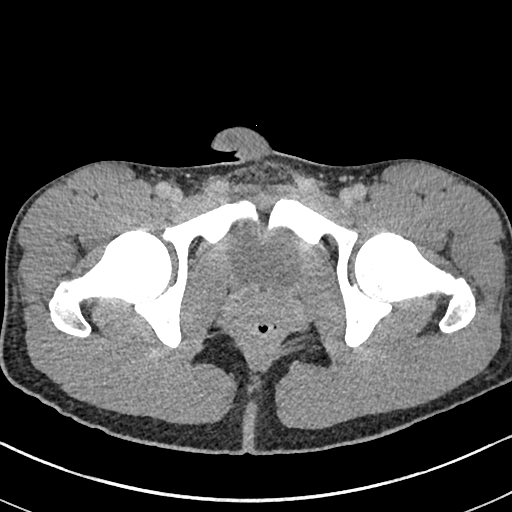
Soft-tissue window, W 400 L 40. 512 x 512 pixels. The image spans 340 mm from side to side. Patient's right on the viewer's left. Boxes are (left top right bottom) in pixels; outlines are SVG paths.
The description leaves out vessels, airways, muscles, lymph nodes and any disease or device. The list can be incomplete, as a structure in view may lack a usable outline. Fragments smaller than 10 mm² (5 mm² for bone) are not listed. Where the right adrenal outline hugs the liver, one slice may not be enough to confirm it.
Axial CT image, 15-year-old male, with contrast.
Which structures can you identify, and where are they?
- Urinary bladder: outline M247 218L253 219L265 229L284 226L298 237L304 250V265L299 280L293 286L287 289L267 285L242 288L236 283L226 257V242L232 226L237 221Z
- Rectum: (247 313 280 345)
- Right proximal femur: outline M132 231L155 237L167 249L171 274L164 290L153 299L142 302L106 295L86 296L78 302V306L90 328L89 332L75 335L59 328L49 308L56 288L63 282L82 277L101 260L111 241Z
- Left proximal femur: outline M381 234L405 238L430 264L447 273L453 280L462 279L469 287L475 303L471 320L457 329L441 330L439 323L448 311L453 294H447L439 288L398 301L370 298L356 279V259L364 243Z
- Other bones: outline M244 200L255 207L257 219L237 218L215 243L209 242L200 234L190 241L187 250V277L180 303L181 338L174 348L166 345L145 318L134 309L137 303L153 300L176 282L178 257L174 245L163 237L165 229L226 203L234 204Z; outline M280 199L296 200L357 234L347 261V280L351 286L357 284L370 299L388 302L391 305L390 311L379 319L368 337L358 346H349L345 341V306L336 269L339 258L338 242L330 233H324L317 243L309 244L285 225L269 228L270 214Z
- Outer skin contour: outline M234 127L251 130L281 152L320 164L359 166L386 160H422L461 174L485 188L510 216L511 222V382L405 429L364 443L310 453L211 455L162 449L113 437L62 415L1 375L2 262L10 229L23 204L52 180L94 162L121 160L153 167L209 164L221 157L216 145L217 137Z